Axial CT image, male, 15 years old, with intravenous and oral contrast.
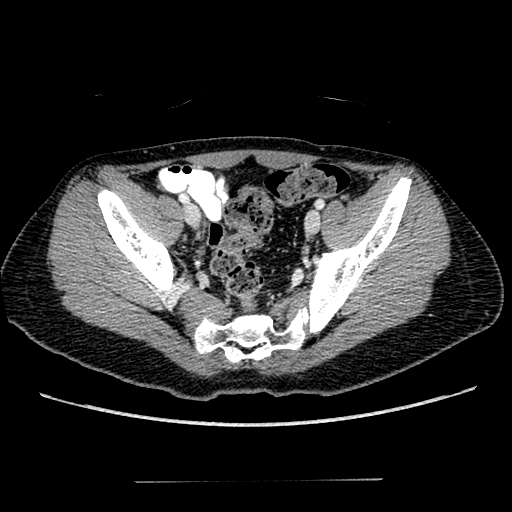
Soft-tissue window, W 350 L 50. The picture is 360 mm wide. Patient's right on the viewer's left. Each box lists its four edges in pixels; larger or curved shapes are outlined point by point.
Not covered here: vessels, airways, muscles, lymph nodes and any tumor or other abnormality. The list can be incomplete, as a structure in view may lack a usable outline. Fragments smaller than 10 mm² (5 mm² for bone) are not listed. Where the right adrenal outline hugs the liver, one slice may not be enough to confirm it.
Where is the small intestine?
Outline (175, 164) (188, 164) (209, 170) (223, 180) (226, 194) (221, 201) (218, 219) (210, 218) (186, 191) (170, 192) (163, 186) (159, 177) (159, 171) (162, 168).
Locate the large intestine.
Outline (314, 162) (343, 166) (351, 174) (351, 185) (330, 199) (316, 196) (289, 207) (279, 204) (276, 207) (273, 225) (263, 239) (263, 247) (249, 252) (264, 274) (266, 283) (255, 301) (257, 309) (244, 312) (240, 301) (210, 271) (211, 250) (205, 243) (208, 222) (222, 218) (224, 202) (242, 184) (260, 185) (262, 177) (272, 170) (293, 170).
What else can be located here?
Bones: outline (105, 189) (113, 192) (124, 203) (138, 226) (151, 238) (162, 243) (167, 250) (173, 271) (171, 280) (173, 288) (167, 294) (159, 291) (115, 244) (98, 203) (98, 194); outline (401, 178) (411, 182) (395, 234) (383, 251) (364, 268) (357, 285) (321, 329) (310, 331) (308, 319) (301, 326) (304, 336) (296, 349) (276, 348) (257, 360) (247, 357) (233, 362) (223, 349) (228, 346) (247, 355) (264, 346) (265, 341) (245, 346) (227, 339) (211, 351) (201, 353) (197, 349) (196, 329) (204, 319) (224, 326) (241, 316) (264, 315) (271, 318) (273, 329) (282, 333) (303, 308) (309, 316) (309, 297) (323, 254) (357, 245) (373, 227) (392, 188)
Skin surface: outline (222, 136) (283, 136) (316, 144) (384, 152) (419, 164) (470, 220) (493, 254) (503, 283) (503, 304) (498, 317) (480, 333) (394, 377) (359, 391) (336, 397) (244, 393) (208, 401) (185, 401) (78, 365) (39, 346) (11, 321) (1, 295) (1, 261) (32, 214) (71, 168) (97, 154)